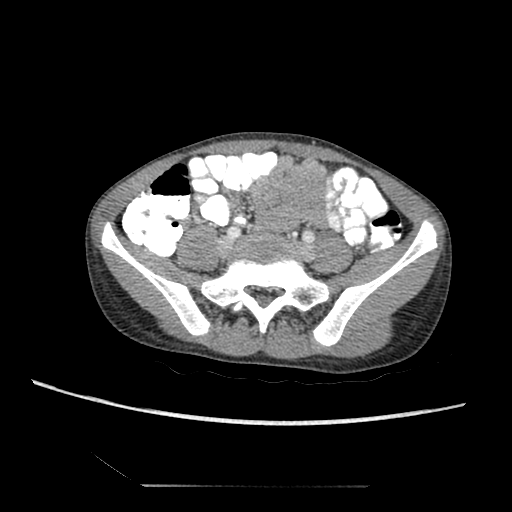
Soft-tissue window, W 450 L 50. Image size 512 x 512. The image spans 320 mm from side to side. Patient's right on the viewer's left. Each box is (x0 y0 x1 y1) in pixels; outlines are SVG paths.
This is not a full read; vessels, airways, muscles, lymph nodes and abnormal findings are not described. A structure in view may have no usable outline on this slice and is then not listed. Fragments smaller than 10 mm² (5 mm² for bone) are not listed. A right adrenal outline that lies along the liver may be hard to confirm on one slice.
CT, axial slice, 10 y, boy.
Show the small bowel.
Outline M268 151L293 156L298 162L314 156L331 170L350 165L361 176L376 183L389 208L367 221V238L358 247H353L332 229L304 228L277 232L244 224L221 227L192 209L195 191L189 177L190 158L209 153L259 154Z.
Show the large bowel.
Outline M178 162L187 164V176L193 192L190 197L189 213L181 224L182 235L177 247L171 255L164 256L134 243L126 235L121 217L127 205L137 195L164 170Z; outline M390 208L395 209L398 212L401 219L402 231L400 237L392 245L373 251H368L367 241L371 232L370 221L372 219L383 216Z.
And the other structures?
- Bone: outline M108 222L121 245L136 261L153 273L167 280L184 285L187 288L197 308L209 323L207 332L199 335H194L189 332L164 295L130 263L115 252L104 247L101 239L104 226Z; outline M241 260L262 265L293 260L310 278L327 286L328 297L305 310L293 305H283L270 318L262 332L257 318L247 306L242 304L237 310L234 309L236 302L222 306L209 299L201 290L203 282L219 278L234 262Z with a hole M247 285L270 289L282 287L285 291L263 308L248 294L245 289Z; outline M425 220L432 225L436 233L437 246L404 266L370 293L346 322L339 339L335 343L327 346L317 341L313 331L329 313L344 290L348 287L370 282L387 271L407 251Z
- Body surface (skin): outline M236 132H285L331 142L394 175L438 209L447 225L451 242L449 288L435 328L414 354L380 369L353 374H325L223 362L156 349L129 338L107 319L94 295L86 261V225L95 203L116 182L148 162L184 146Z